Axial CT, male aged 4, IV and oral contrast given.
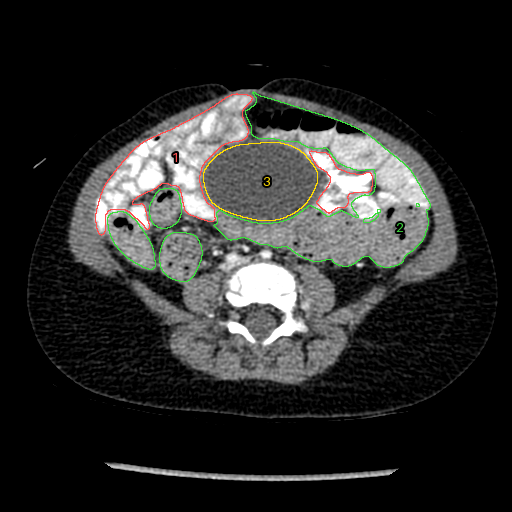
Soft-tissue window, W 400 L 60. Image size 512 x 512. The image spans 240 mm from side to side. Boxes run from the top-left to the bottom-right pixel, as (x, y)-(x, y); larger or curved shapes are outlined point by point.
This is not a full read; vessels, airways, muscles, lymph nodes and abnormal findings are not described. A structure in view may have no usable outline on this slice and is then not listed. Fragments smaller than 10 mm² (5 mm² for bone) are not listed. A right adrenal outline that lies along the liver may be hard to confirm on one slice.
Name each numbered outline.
1: small intestine
2: large intestine
3: urinary bladder
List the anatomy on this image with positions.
[{"structure": "small intestine", "location": ["outline (236, 93) (252, 97) (242, 111) (247, 136) (222, 145) (204, 163) (199, 176) (203, 195) (214, 208) (215, 219) (207, 221) (188, 214) (179, 188) (162, 183) (132, 202) (144, 205) (148, 229) (128, 211) (111, 209) (105, 215) (105, 231) (99, 234) (95, 213) (100, 194) (128, 154) (143, 141)", "outline (311, 150) (326, 152) (339, 169) (347, 172) (356, 174) (370, 172) (372, 175) (371, 190) (368, 192) (350, 193) (347, 197) (348, 203) (345, 207) (338, 207) (329, 213) (326, 212) (316, 203) (316, 201) (328, 185) (330, 177) (315, 164) (309, 153)"]},
{"structure": "large intestine", "location": ["outline (117, 211) (123, 211) (129, 214) (137, 221) (146, 234) (152, 245) (154, 253) (155, 266) (152, 269) (142, 267) (133, 262) (114, 244) (108, 230) (107, 217) (110, 213)", "outline (163, 188) (173, 188) (177, 190) (181, 203) (181, 214) (178, 221) (167, 228) (160, 228) (154, 225) (149, 215) (150, 202) (155, 193) (159, 189)", "outline (172, 232) (186, 232) (193, 234) (197, 237) (201, 245) (201, 260) (194, 275) (187, 281) (179, 281) (168, 277) (160, 267) (159, 252) (162, 242) (164, 238)", "outline (253, 91) (350, 124) (374, 138) (411, 170) (430, 207) (426, 210) (428, 225) (422, 241) (401, 263) (383, 267) (368, 256) (348, 266) (338, 265) (331, 259) (312, 261) (286, 246) (277, 248) (244, 237) (227, 239) (213, 225) (217, 222) (218, 210) (252, 222) (271, 223) (290, 218) (308, 205) (327, 216) (342, 210) (357, 217) (351, 202) (374, 190) (373, 169) (346, 167) (324, 147) (312, 148) (297, 141) (253, 136) (245, 114) (245, 110) (256, 101)"]},
{"structure": "urinary bladder", "location": ["outline (260, 142) (280, 142) (299, 149) (317, 171) (317, 183) (307, 202) (280, 219) (256, 220) (225, 211) (211, 202) (204, 187) (204, 169) (217, 154) (235, 145)"]},
{"structure": "bones", "location": ["outline (259, 263) (282, 268) (293, 277) (296, 295) (290, 311) (291, 317) (304, 326) (301, 330) (294, 330) (290, 335) (280, 335) (267, 344) (263, 342) (285, 321) (286, 313) (268, 302) (255, 301) (236, 306) (226, 296) (232, 290) (229, 281) (236, 273) (242, 268)", "(227, 321)-(254, 342)"]},
{"structure": "skin surface", "location": ["outline (284, 77) (342, 88) (376, 102) (417, 131) (456, 173) (483, 226) (497, 283) (495, 318) (477, 357) (451, 384) (413, 406) (386, 415) (335, 421) (268, 421) (160, 409) (104, 397) (74, 383) (43, 351) (32, 328) (27, 306) (28, 271) (34, 245) (52, 200) (68, 173) (100, 137) (164, 93) (206, 83) (248, 88)"]}]